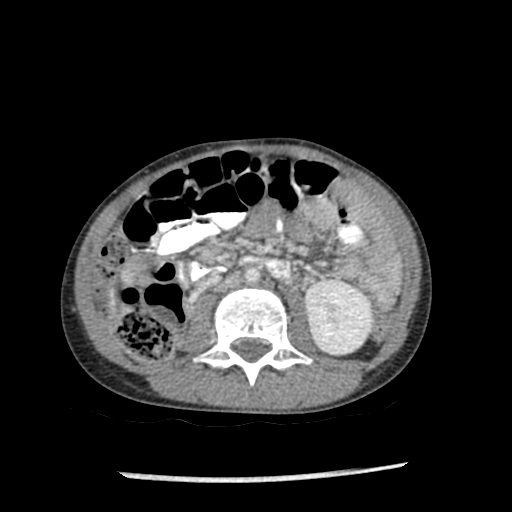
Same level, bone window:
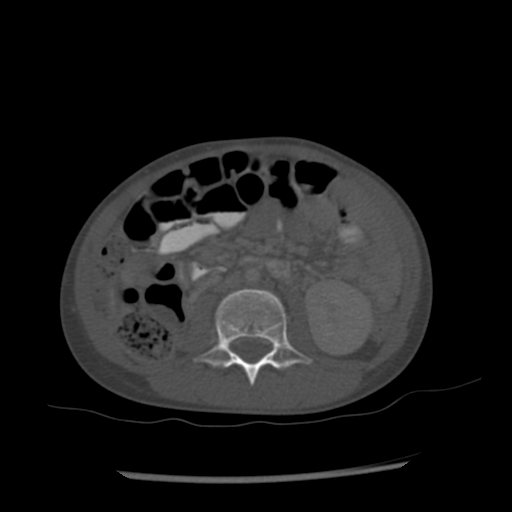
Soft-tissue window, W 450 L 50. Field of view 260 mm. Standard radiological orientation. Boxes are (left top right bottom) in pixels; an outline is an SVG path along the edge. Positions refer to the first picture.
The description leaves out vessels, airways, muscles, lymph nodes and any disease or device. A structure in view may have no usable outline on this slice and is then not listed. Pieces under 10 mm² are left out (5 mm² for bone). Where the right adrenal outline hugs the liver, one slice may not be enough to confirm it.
Transverse CT slice, 7-year-old female, IV and oral contrast given.
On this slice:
| Structure | Location |
|---|---|
| Large intestine | outline M112 232L124 237L130 251L117 276L118 283L123 288L132 285L138 288L143 306L165 319L184 341L183 347L178 348L173 357L164 363L140 364L128 358L105 329L92 303L90 284L94 263L103 239Z; (372 313 392 343) |
| Small intestine | outline M235 147L324 160L352 177L384 215L403 259L404 270L395 307L379 312L367 292L347 280L335 278L334 259L325 244L280 236L250 240L235 233L214 257L229 271L212 273L189 294V320L182 330L146 306L137 285L123 286L118 277L132 251L117 225L122 211L160 174L197 158Z; outline M244 255H258L265 257L281 258L289 261L292 272V284L290 286H285L281 284L262 266L258 264L244 267H236V262L241 256Z |
| Left kidney | outline M327 279L340 280L357 288L367 297L372 309V322L367 338L357 349L342 355H330L316 345L307 318L305 306L307 289L314 282Z |
| Bones | outline M244 288L267 290L279 299L286 316L288 341L298 352L311 359L310 363L297 362L279 369L266 364L259 369L251 385L244 369L235 363L222 367L194 360L218 342L215 316L220 302L228 294Z with a hole M244 336L264 338L272 344V349L256 362L249 363L229 348L233 340Z |
| Skin surface | outline M271 137L305 140L355 161L387 183L412 213L429 258L431 304L422 339L409 362L385 385L354 402L301 415L169 409L129 399L101 385L83 369L72 353L64 333L60 308L66 262L88 218L126 179L172 153L206 144Z |